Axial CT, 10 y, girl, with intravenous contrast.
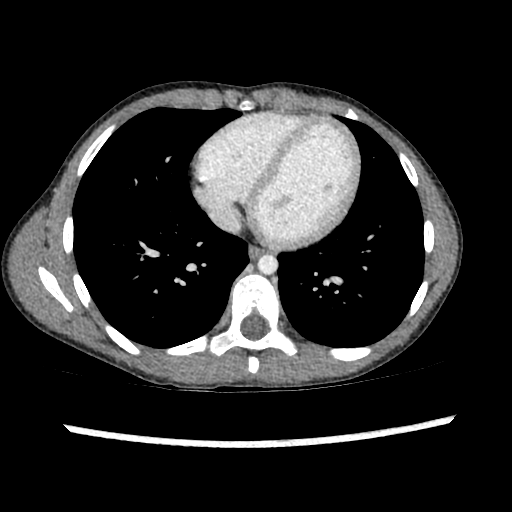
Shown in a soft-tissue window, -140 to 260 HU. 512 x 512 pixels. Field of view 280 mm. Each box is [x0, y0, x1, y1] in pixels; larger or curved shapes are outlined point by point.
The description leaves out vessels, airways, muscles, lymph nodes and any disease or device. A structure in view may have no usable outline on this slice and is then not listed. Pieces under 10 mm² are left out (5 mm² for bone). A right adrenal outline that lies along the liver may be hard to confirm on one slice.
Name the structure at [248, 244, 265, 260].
Esophagus.
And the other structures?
Right lung: outline 153,108 224,108 238,113 199,143 189,158 185,177 191,197 210,222 247,246 247,262 231,282 227,302 217,320 198,337 168,347 135,341 117,329 102,314 90,294 74,254 74,199 84,173 120,127 with a hole 139,239 158,249 162,255 147,257 141,262 135,254 140,250 with a hole 189,261 198,264 198,276 184,269 with a hole 175,275 180,275 187,285 175,284; 83.7 cm²
Heart: outline 260,110 332,116 349,130 359,150 357,188 343,218 319,239 290,250 273,249 251,237 226,231 211,220 192,192 191,165 196,152 231,121; 55.7 cm²
Spinal canal: outline 252,314 263,317 269,325 269,330 267,333 256,340 251,340 243,336 239,330 241,321
Left lung: outline 344,119 370,128 393,151 413,187 423,221 423,272 409,308 388,333 366,345 336,347 305,337 292,324 280,297 278,269 281,254 311,248 331,236 346,221 354,205 362,176 362,154 356,136 with a hole 331,273 340,275 346,283 326,288 321,280; 55.1 cm²
Bones: outline 40,267 48,271 56,279 57,284 62,293 73,307 71,311 68,311 46,289 38,273 38,268; [62, 217, 73, 252]; [73, 274, 89, 306]; outline 111,126 113,126 113,128 107,138 84,171 80,175 78,175 77,172 79,164 88,148 106,129; outline 106,326 109,326 120,333 132,343 139,352 136,354 130,353 117,344 106,331; outline 203,336 205,337 206,345 202,351 193,352 187,355 173,355 168,353 167,351 170,348 185,344; outline 250,274 265,278 273,287 278,302 276,328 292,343 296,350 292,355 275,347 255,349 233,346 219,355 210,350 212,339 226,332 232,322 232,295 235,285 243,277 with a hole 254,306 268,320 271,327 266,335 256,341 245,338 239,330 240,322; [240, 101, 250, 109]; [248, 357, 258, 373]; outline 340,348 368,348 369,352 367,355 356,360 346,361 334,357 331,353 333,349; [346, 109, 357, 118]; [400, 154, 418, 185]; [410, 282, 427, 315]; [424, 221, 434, 252]
Skin surface: outline 180,81 240,86 290,82 332,90 365,106 416,149 440,181 455,209 461,229 461,260 455,281 441,307 408,347 369,373 330,385 192,391 156,385 130,375 48,335 18,310 1,286 0,271 1,245 16,223 48,186 75,143 101,116 140,90